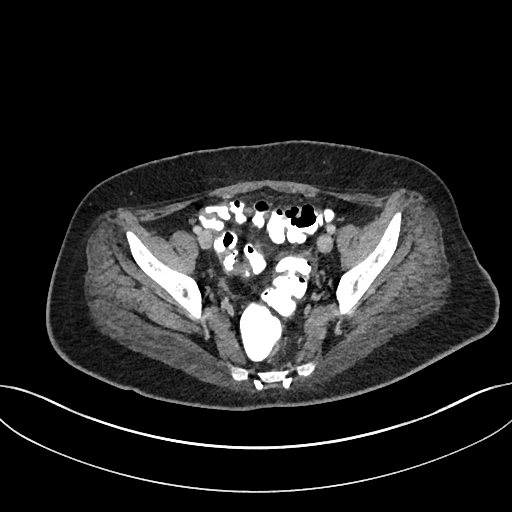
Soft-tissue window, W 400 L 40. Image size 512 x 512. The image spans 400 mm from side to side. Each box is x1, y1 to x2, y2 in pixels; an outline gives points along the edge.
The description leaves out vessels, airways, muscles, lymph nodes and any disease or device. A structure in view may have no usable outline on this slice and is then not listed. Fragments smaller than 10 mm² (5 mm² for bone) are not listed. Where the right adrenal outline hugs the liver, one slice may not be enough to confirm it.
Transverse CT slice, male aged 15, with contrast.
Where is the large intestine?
Outline [238, 196, 250, 206, 261, 198, 279, 205, 311, 203, 320, 209, 331, 208, 336, 215, 301, 243, 275, 248, 259, 273, 250, 277, 232, 277, 224, 273, 213, 248, 213, 232, 200, 224, 198, 213, 204, 205, 228, 202]; outline [293, 250, 303, 250, 313, 259, 307, 286, 295, 310, 281, 322, 280, 346, 277, 352, 272, 357, 255, 361, 244, 349, 240, 318, 246, 307, 251, 302, 256, 302, 262, 291, 273, 281, 278, 261]; 66.0 cm².
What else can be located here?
- Bones: outline [129, 231, 137, 237, 156, 259, 170, 269, 190, 277, 196, 283, 201, 297, 201, 309, 198, 318, 194, 317, 138, 265, 132, 255, 127, 238, 127, 233]; outline [225, 362, 229, 362, 234, 367, 244, 370, 247, 373, 246, 378, 235, 379, 230, 372, 223, 368, 223, 364]; x1=254 y1=380 x2=262 y2=389; outline [279, 371, 286, 371, 287, 373, 284, 377, 291, 378, 291, 381, 287, 387, 283, 385, 282, 379, 270, 381, 263, 379, 259, 375, 260, 373]; x1=298 y1=364 x2=313 y2=375; outline [397, 213, 400, 215, 400, 227, 397, 243, 391, 257, 350, 310, 342, 313, 336, 295, 340, 279, 346, 272, 362, 262, 375, 249, 392, 218]
- Skin surface: outline [291, 140, 329, 142, 404, 156, 434, 172, 450, 192, 465, 234, 497, 290, 499, 312, 492, 329, 430, 366, 386, 387, 328, 403, 249, 411, 203, 409, 151, 399, 93, 377, 69, 364, 56, 352, 46, 328, 50, 280, 70, 221, 83, 198, 95, 186, 140, 164, 186, 152]